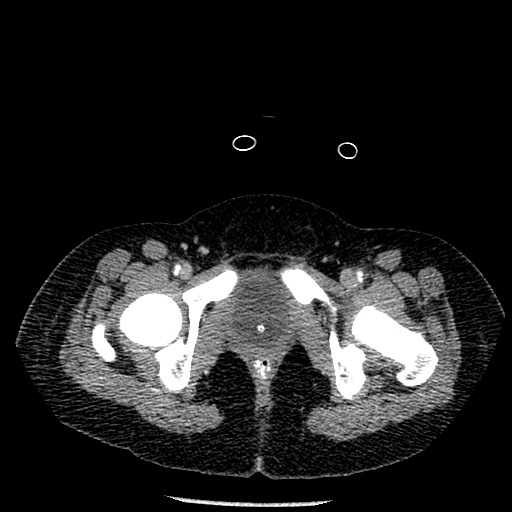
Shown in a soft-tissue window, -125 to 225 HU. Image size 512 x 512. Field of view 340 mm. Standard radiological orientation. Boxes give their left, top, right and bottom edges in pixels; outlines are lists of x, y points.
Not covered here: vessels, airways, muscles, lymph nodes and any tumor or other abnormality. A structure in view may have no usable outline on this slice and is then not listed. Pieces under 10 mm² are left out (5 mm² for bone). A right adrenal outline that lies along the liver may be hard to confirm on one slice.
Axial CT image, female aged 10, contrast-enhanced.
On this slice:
[{"structure": "urinary bladder", "location": ["outline (252, 270) (260, 270) (276, 278) (287, 291) (293, 306) (294, 328) (290, 340) (281, 349) (268, 354) (240, 349) (230, 341) (225, 328) (226, 310) (234, 287) (244, 273)"]},
{"structure": "rectum", "location": ["left=252, top=357, right=272, bottom=385"]},
{"structure": "right proximal femur", "location": ["outline (99, 325) (102, 325) (104, 327) (103, 335) (105, 340) (111, 346) (115, 353) (115, 358) (111, 361) (105, 359) (99, 353) (94, 345) (92, 334) (94, 329)", "outline (152, 293) (162, 294) (171, 299) (177, 305) (181, 316) (179, 330) (175, 337) (168, 343) (160, 346) (146, 346) (137, 343) (128, 337) (119, 325) (121, 315) (133, 301)"]},
{"structure": "left proximal femur", "location": ["outline (366, 308) (373, 308) (385, 314) (406, 329) (420, 335) (430, 345) (437, 362) (426, 379) (413, 386) (403, 384) (396, 375) (405, 365) (366, 344) (353, 333) (351, 327) (355, 315)"]},
{"structure": "other bones", "location": ["outline (226, 270) (233, 272) (235, 275) (233, 286) (224, 298) (209, 301) (203, 307) (197, 326) (198, 333) (190, 363) (189, 380) (181, 389) (171, 390) (160, 378) (160, 365) (155, 355) (166, 344) (174, 343) (179, 338) (182, 339) (184, 344) (187, 341) (190, 325) (189, 307) (182, 296) (188, 290)", "outline (296, 269) (302, 270) (314, 280) (325, 294) (326, 299) (314, 297) (307, 304) (299, 302) (283, 278) (283, 275) (286, 271)", "left=329, top=332, right=365, bottom=398"]},
{"structure": "outer skin contour", "location": ["outline (249, 194) (301, 198) (364, 228) (401, 228) (431, 234) (465, 255) (493, 289) (501, 305) (502, 319) (485, 368) (450, 421) (414, 455) (374, 471) (308, 481) (279, 481) (260, 475) (221, 477) (177, 471) (148, 463) (71, 428) (42, 396) (20, 354) (18, 331) (37, 291) (73, 248) (109, 228) (143, 222) (178, 222) (224, 200)"]}]